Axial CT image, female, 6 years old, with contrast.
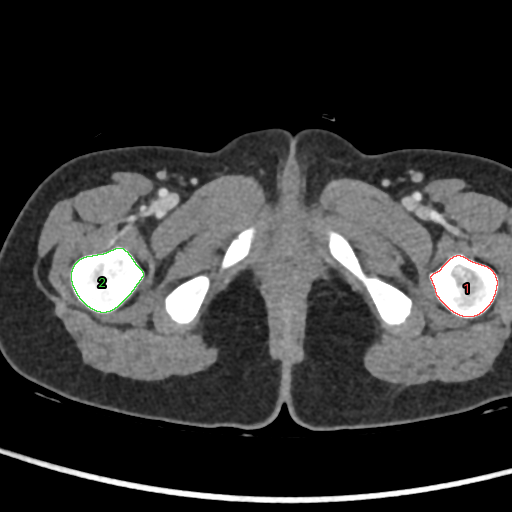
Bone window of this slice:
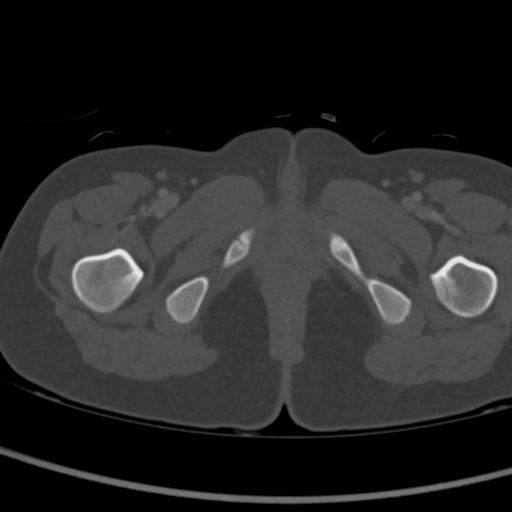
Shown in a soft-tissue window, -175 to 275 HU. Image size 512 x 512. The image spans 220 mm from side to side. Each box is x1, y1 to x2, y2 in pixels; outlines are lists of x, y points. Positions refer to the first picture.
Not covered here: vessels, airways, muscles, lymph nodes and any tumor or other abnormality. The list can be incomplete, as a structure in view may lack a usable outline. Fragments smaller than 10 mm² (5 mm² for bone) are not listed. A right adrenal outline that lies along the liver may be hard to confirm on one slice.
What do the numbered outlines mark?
1: upper left femur
2: upper right femur
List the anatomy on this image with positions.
- Upper right femur: outline [115, 248, 123, 248, 127, 251, 142, 270, 143, 276, 131, 293, 117, 307, 106, 312, 96, 311, 87, 306, 77, 295, 72, 285, 71, 271, 79, 259, 102, 254]; area 6.1 cm²
- Upper left femur: outline [456, 255, 487, 266, 493, 271, 497, 280, 492, 301, 482, 312, 474, 316, 462, 316, 450, 310, 436, 295, 430, 278, 433, 273]; area 5.4 cm²
- Remaining bones: x1=165 y1=276 x2=208 y2=323; outline [249, 229, 252, 229, 253, 232, 247, 254, 235, 263, 227, 267, 224, 267, 223, 261, 228, 248, 242, 232]; outline [331, 232, 338, 234, 347, 242, 357, 260, 361, 272, 366, 278, 375, 278, 392, 286, 411, 301, 410, 312, 401, 323, 387, 323, 380, 315, 364, 282, 333, 256, 329, 247]
- Body surface (skin): outline [263, 129, 323, 129, 371, 152, 439, 149, 510, 165, 510, 400, 446, 417, 387, 427, 319, 431, 281, 419, 257, 431, 240, 433, 143, 419, 79, 403, 34, 384, 1, 359, 1, 238, 33, 192, 52, 172, 74, 158, 99, 150, 142, 145, 208, 150]